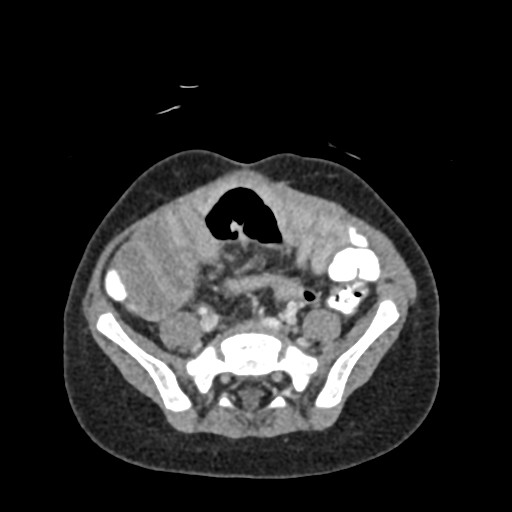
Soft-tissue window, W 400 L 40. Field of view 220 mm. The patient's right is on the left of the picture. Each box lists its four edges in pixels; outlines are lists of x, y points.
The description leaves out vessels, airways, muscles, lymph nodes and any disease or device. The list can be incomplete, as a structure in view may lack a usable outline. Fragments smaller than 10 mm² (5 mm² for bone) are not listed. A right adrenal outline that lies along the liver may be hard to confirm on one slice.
CT, axial slice, 3-year-old boy, contrast given.
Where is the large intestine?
Outline (109, 268) (112, 268) (119, 277) (130, 302) (137, 310) (135, 312) (132, 312) (125, 308) (109, 296) (105, 291) (104, 277); left=324, top=280, right=369, bottom=317.
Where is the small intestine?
Outline (240, 179) (258, 183) (360, 229) (377, 254) (381, 271) (379, 278) (332, 281) (300, 269) (293, 256) (285, 251) (230, 243) (213, 261) (198, 267) (196, 288) (189, 299) (158, 321) (146, 319) (131, 300) (115, 268) (115, 255) (124, 240) (148, 222) (192, 198); left=222, top=274, right=301, bottom=294.
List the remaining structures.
- Bones: outline (107, 313) (113, 316) (124, 333) (139, 348) (164, 363) (172, 372) (179, 389) (190, 403) (189, 407) (178, 411) (166, 407) (149, 372) (130, 353) (97, 328) (100, 316); outline (243, 333) (265, 334) (276, 338) (281, 344) (277, 353) (278, 362) (286, 356) (289, 346) (314, 358) (317, 366) (308, 374) (305, 386) (297, 390) (292, 376) (284, 369) (262, 374) (221, 371) (212, 377) (207, 391) (202, 392) (195, 377) (188, 372) (187, 364) (208, 347) (212, 347) (215, 356) (223, 362) (225, 357) (221, 350) (221, 343) (227, 338); left=220, top=398, right=230, bottom=406; left=271, top=397, right=284, bottom=406; outline (385, 300) (390, 300) (394, 304) (398, 314) (396, 320) (388, 326) (356, 360) (347, 376) (340, 400) (330, 407) (318, 406) (316, 400) (326, 384) (330, 370) (339, 357) (354, 345) (366, 332) (377, 313) (379, 305)
- Skin surface: outline (187, 150) (205, 150) (242, 161) (277, 154) (332, 160) (365, 180) (415, 237) (428, 260) (437, 287) (439, 380) (427, 415) (397, 446) (363, 463) (320, 475) (281, 479) (212, 477) (134, 465) (105, 451) (81, 427) (68, 399) (62, 361) (63, 317) (74, 272) (93, 232) (128, 186) (156, 162)